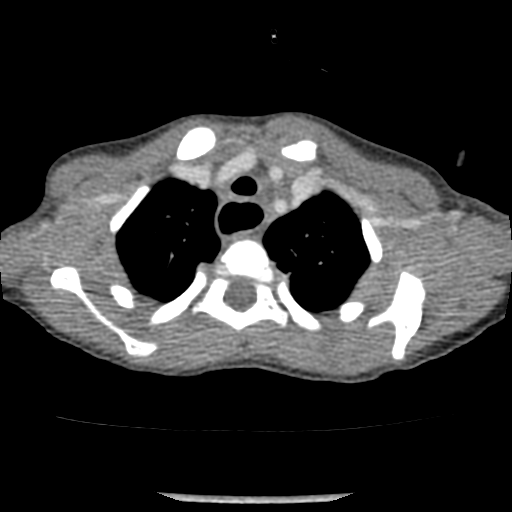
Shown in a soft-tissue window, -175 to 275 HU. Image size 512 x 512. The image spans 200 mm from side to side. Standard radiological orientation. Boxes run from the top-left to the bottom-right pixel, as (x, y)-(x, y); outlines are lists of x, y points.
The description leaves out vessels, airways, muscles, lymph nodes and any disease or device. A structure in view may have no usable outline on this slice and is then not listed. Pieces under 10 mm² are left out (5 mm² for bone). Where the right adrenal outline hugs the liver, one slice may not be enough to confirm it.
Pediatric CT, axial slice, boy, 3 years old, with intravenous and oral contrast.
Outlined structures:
| Structure | Location |
|---|---|
| Right lung | outline (168, 179) (213, 193) (216, 205) (212, 222) (219, 248) (211, 260) (196, 264) (193, 277) (183, 291) (171, 299) (160, 300) (135, 287) (120, 259) (116, 237) (152, 189) |
| Esophagus | outline (229, 198) (252, 198) (260, 201) (267, 210) (267, 220) (264, 225) (254, 233) (243, 237) (234, 239) (222, 238) (215, 225) (215, 214) (219, 205) |
| Vertebral canal | outline (239, 279) (245, 279) (249, 281) (253, 285) (255, 291) (254, 302) (252, 306) (248, 309) (234, 309) (230, 307) (226, 301) (227, 287) (231, 282) |
| Left lung | outline (325, 192) (343, 202) (357, 220) (369, 260) (339, 303) (315, 310) (308, 309) (296, 299) (292, 292) (292, 271) (271, 257) (264, 237) (279, 218) |
| Bone | outline (62, 267) (72, 267) (76, 270) (81, 289) (86, 295) (85, 296) (99, 313) (113, 326) (122, 330) (128, 336) (138, 341) (154, 344) (156, 346) (155, 349) (147, 355) (130, 354) (127, 351) (126, 345) (119, 334) (101, 321) (77, 294) (66, 289) (55, 288) (52, 285) (50, 278) (55, 270); outline (141, 186) (146, 186) (148, 190) (125, 218) (121, 225) (115, 231) (112, 231) (110, 229) (110, 222) (112, 218) (127, 203) (137, 189); (111, 285)-(133, 308); outline (199, 271) (205, 275) (205, 284) (190, 301) (185, 309) (178, 315) (167, 321) (152, 323) (151, 318) (154, 313) (162, 306) (180, 296) (192, 284); outline (198, 127) (208, 128) (213, 132) (215, 137) (213, 147) (204, 154) (195, 158) (186, 160) (179, 159) (177, 157) (177, 149) (180, 142) (190, 130); outline (218, 278) (226, 280) (228, 283) (223, 293) (222, 301) (237, 312) (246, 311) (256, 302) (257, 284) (267, 286) (278, 307) (287, 315) (285, 324) (282, 325) (272, 319) (261, 319) (238, 330) (205, 311) (194, 311) (193, 309) (203, 300) (213, 281); outline (243, 240) (250, 240) (257, 243) (264, 251) (268, 261) (268, 266) (272, 272) (272, 278) (269, 281) (259, 281) (254, 277) (246, 275) (230, 273) (224, 274) (217, 271) (223, 263) (221, 257) (230, 246) (238, 241); outline (282, 281) (285, 283) (287, 290) (293, 300) (317, 321) (319, 324) (318, 328) (308, 329) (300, 325) (293, 319) (289, 310) (281, 301) (278, 294) (278, 285); (281, 140)-(316, 161); (340, 302)-(363, 322); (362, 218)-(382, 262); outline (403, 271) (415, 276) (421, 281) (424, 298) (421, 303) (420, 323) (405, 345) (403, 356) (396, 359) (392, 355) (392, 348) (395, 341) (394, 324) (386, 320) (370, 327) (368, 323) (372, 318) (383, 313) (391, 305) (400, 274) |
| Body surface (skin) | outline (283, 111) (319, 116) (416, 158) (461, 191) (509, 216) (511, 272) (507, 301) (510, 306) (505, 312) (464, 345) (420, 365) (366, 381) (328, 382) (254, 369) (222, 370) (193, 376) (130, 370) (62, 341) (1, 297) (1, 229) (24, 216) (35, 205) (50, 169) (66, 153) (89, 144) (131, 136) (193, 114) |